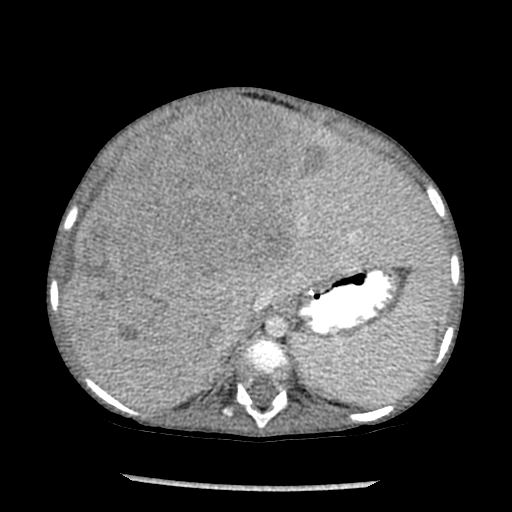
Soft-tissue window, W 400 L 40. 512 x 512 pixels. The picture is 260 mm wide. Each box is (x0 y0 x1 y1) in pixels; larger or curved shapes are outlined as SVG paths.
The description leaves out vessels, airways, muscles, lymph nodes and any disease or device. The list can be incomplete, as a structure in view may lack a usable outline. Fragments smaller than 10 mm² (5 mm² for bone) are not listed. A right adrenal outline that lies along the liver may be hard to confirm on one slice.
CT, axial slice, 3-year-old boy, with intravenous and oral contrast.
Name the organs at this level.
Liver, right adrenal, vertebral canal, spleen, stomach and left adrenal.
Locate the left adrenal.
Outline M302 382L311 386L330 399H325L315 394L314 395L316 399L314 401L312 395L302 386Z.
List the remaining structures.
Liver: outline M233 96H247L282 107L338 132L390 160L421 188L437 216L448 253L450 297L447 322L442 324L443 285L432 271L389 264L354 267L302 285L272 302L209 383L194 396L164 409L135 407L113 395L91 375L76 354L68 333L63 294L78 228L134 141L185 112Z; area 185.2 cm²
Right adrenal: outline M219 381V387L212 397L207 401H204L212 392L213 389L211 388L197 403H193V401L205 389Z
Vertebral canal: (248 376 276 402)
Spleen: outline M420 273L430 274L439 284V328L432 359L406 394L383 405H360L327 393L299 374L292 344L295 331L332 339L366 328L396 305L408 280Z; area 28.7 cm²
Stomach: outline M371 268H398L404 272L394 301L382 315L361 327L331 336H314L304 330L297 309L309 289L320 288L350 272Z; area 13.1 cm²
Bone: (50 282 57 309); (64 208 76 228); outline M88 380H90L123 406L135 413L124 411L107 402L88 385Z; (224 409 231 415); outline M239 385H241L251 400V403L249 405L250 408L259 414L263 415L271 411L274 408V399L282 391L285 392L286 403L262 426H259L256 419L248 412L246 405L238 400Z; (251 341 285 367); (351 406 392 421); (428 188 444 215); (437 328 452 361); (451 256 459 283)
Body surface (skin): outline M235 86L282 92L329 106L370 124L410 153L437 185L447 203L457 231L464 271L463 305L457 336L447 363L428 391L407 410L387 421L336 432L270 437L151 427L121 417L96 402L72 376L56 347L46 305L50 255L64 210L95 156L116 133L149 111L183 96Z